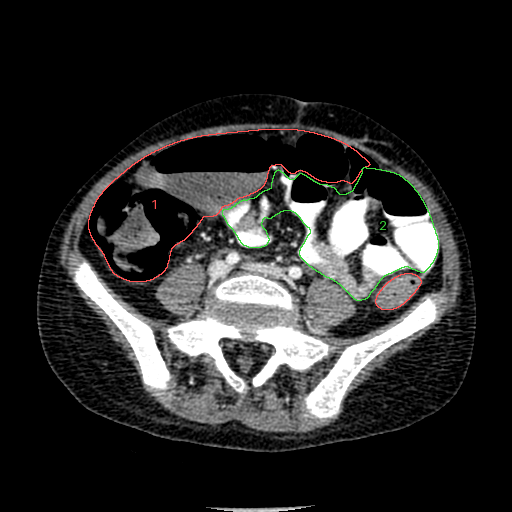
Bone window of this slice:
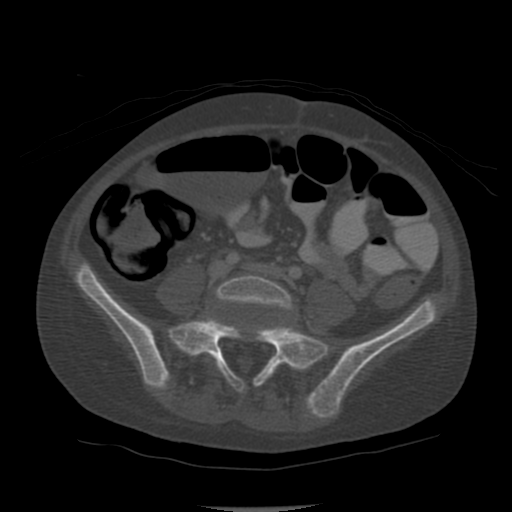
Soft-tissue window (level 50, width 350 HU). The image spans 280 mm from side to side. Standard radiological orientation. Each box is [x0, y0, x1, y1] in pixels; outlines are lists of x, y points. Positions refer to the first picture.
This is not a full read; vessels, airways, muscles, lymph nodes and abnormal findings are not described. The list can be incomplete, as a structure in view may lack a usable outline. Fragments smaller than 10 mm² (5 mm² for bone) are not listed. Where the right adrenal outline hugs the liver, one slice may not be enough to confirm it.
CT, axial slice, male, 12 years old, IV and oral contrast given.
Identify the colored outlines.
1: large bowel
2: small bowel
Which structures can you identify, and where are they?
- Large bowel: outline 258,129 297,129 328,136 356,150 370,164 352,183 321,181 301,170 290,173 280,164 272,165 260,189 223,206 216,215 204,216 192,232 171,249 167,267 161,274 146,281 129,281 112,272 90,235 88,219 96,199 115,178 144,156 174,142 201,135; [375, 273, 421, 309]
- Small bowel: outline 363,167 394,172 407,180 423,200 438,239 436,256 424,272 402,267 385,275 365,299 354,299 338,283 313,269 300,257 300,247 310,230 294,212 284,210 262,220 269,240 261,247 243,245 222,215 223,209 270,188 274,172 278,169 290,179 302,173 345,194 353,189
- Bone: outline 84,263 113,299 152,331 155,345 169,374 163,388 144,382 140,363 125,335 75,280 76,272; outline 209,318 223,325 233,326 240,336 223,336 218,340 218,345 227,366 244,384 241,391 238,391 230,384 219,369 214,357 206,352 191,355 179,348 169,336 170,333 168,330 171,328 192,321 207,321; [218, 275, 291, 308]; outline 275,327 285,327 293,331 298,331 306,336 319,340 325,344 328,349 326,354 301,370 285,362 278,364 273,372 260,385 256,386 253,383 253,379 276,352 275,347 271,343 256,339 258,335 257,331; outline 427,299 435,306 433,321 394,342 363,366 345,389 335,413 325,417 312,413 307,406 306,399 328,376 347,348 387,331
- Body surface (skin): outline 244,93 279,94 340,104 369,116 420,156 453,206 467,241 473,275 473,350 457,392 443,407 424,419 389,433 293,451 256,452 210,447 157,437 102,417 83,406 50,367 38,332 38,279 50,232 66,204 99,168 155,123 193,104